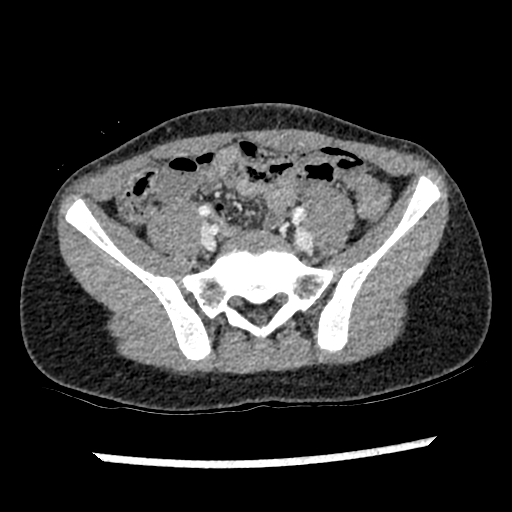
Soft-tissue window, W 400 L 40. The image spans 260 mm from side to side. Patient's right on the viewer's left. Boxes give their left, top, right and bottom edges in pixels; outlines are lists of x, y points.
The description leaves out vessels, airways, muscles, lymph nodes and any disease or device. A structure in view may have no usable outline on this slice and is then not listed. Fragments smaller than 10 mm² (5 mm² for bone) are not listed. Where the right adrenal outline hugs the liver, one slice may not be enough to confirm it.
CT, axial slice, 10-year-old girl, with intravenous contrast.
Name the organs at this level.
Large intestine and small intestine.
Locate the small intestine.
Outline (239, 140) (286, 152) (321, 146) (342, 148) (362, 157) (370, 165) (371, 173) (388, 184) (391, 190) (358, 200) (355, 190) (342, 181) (311, 183) (273, 229) (264, 228) (269, 205) (261, 191) (247, 197) (224, 185) (206, 195) (198, 190) (184, 200) (169, 203) (159, 202) (153, 196) (161, 169) (170, 158) (194, 156); outline (209, 201) (222, 202) (226, 209) (225, 220) (229, 223) (241, 226) (243, 229) (234, 237) (224, 237) (222, 235) (221, 226) (217, 223) (213, 223) (210, 221) (211, 211) (208, 205); about 27.7 cm² on this slice.
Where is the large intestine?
At left=115, top=167, right=159, bottom=225; left=358, top=195, right=390, bottom=220; about 6.6 cm² on this slice.
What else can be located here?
Skeleton: outline (78, 199) (83, 201) (112, 243) (130, 261) (154, 276) (169, 277) (174, 281) (184, 301) (198, 316) (205, 330) (210, 350) (204, 357) (188, 358) (179, 346) (163, 304) (150, 288) (66, 220) (67, 211); outline (269, 250) (290, 253) (306, 266) (333, 273) (329, 283) (306, 309) (296, 310) (264, 336) (231, 324) (223, 310) (213, 317) (207, 315) (182, 281) (188, 275) (209, 269) (220, 257) (234, 251) (259, 255) with a hole (281, 291) (288, 295) (288, 301) (266, 325) (260, 327) (226, 305) (232, 295) (261, 303); outline (422, 176) (436, 185) (440, 193) (439, 197) (387, 249) (361, 283) (352, 302) (348, 318) (347, 340) (343, 346) (331, 351) (322, 348) (317, 336) (320, 316) (333, 297) (342, 275) (347, 269) (377, 251) (393, 233)
Outer skin contour: outline (251, 103) (287, 103) (319, 110) (364, 128) (413, 142) (443, 165) (469, 208) (489, 272) (491, 315) (478, 351) (460, 368) (426, 383) (320, 406) (262, 403) (194, 414) (166, 414) (86, 395) (49, 379) (35, 365) (24, 344) (20, 326) (20, 291) (32, 246) (58, 189) (85, 164) (162, 122) (196, 110)